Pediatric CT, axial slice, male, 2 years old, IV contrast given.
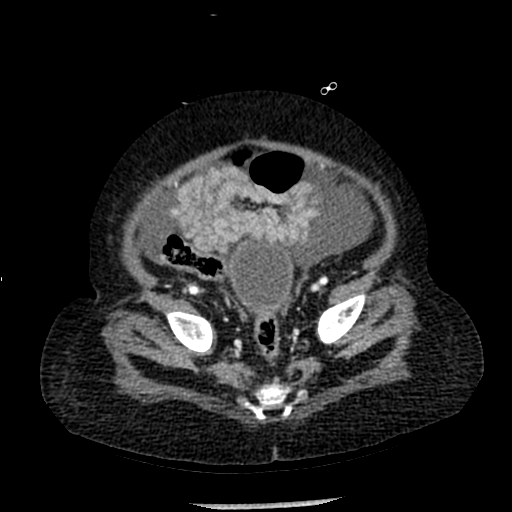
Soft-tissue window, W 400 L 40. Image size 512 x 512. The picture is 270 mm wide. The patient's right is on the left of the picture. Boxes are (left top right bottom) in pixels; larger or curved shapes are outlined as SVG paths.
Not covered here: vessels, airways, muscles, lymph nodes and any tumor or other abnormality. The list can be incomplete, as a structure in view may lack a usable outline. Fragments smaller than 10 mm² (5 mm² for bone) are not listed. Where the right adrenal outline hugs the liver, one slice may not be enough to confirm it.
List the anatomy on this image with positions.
Large bowel: outline M170 231L180 235L197 250L221 256L225 260L227 266V277L225 280L222 282L203 280L191 273L175 270L163 262L159 257V249L166 234Z
Small bowel: outline M246 147L257 152L287 150L298 153L307 161L302 177L312 178L322 185L324 210L311 220L306 245L288 247L262 243L243 235L225 254L205 251L186 238L171 217L170 208L178 204L175 191L179 187L234 151Z
Bladder: outline M246 240L256 244L281 247L290 256L292 284L284 302L277 309H269L261 305H245L232 288L229 278L230 258L236 248Z
Rectum: (252 307 278 362)
Bone: (168 312 212 352); outline M273 385L276 387L283 386L289 389L283 400L286 404L294 400L296 397V393L299 390L306 392L307 399L305 402L296 403L294 405L295 409H291L286 417L282 415L286 411L282 407L276 409H263L261 413L264 416L262 418H259L252 409L242 408L239 405L237 399L240 396H243L253 406H258L260 404V401L256 396V392L262 388H267Z; outline M360 295L364 297L363 304L351 326L336 340L328 343L323 341L318 333V323L322 314L339 303Z
Body surface (skin): outline M257 89L291 92L330 105L368 132L400 168L423 212L431 274L466 311L479 336L483 365L474 388L457 411L437 423L365 449L299 461L255 466L201 465L138 455L81 437L59 419L46 401L40 385V360L55 318L88 288V230L106 179L131 143L177 107L205 96Z